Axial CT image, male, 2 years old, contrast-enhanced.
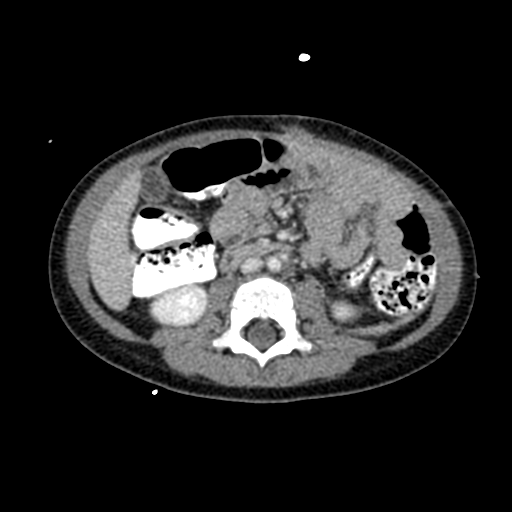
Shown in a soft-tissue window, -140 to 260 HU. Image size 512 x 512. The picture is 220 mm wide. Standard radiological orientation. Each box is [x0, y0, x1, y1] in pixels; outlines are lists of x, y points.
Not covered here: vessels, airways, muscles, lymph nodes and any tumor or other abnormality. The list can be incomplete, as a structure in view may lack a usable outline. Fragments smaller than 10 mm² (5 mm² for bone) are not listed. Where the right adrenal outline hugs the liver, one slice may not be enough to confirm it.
Anatomy:
| Structure | Location |
|---|---|
| Liver | outline 135,170 140,172 138,199 129,216 126,233 131,297 123,310 115,311 102,300 90,278 88,239 102,204 116,186; 8.5 cm² |
| Large intestine | outline 145,204 175,208 210,230 216,243 215,278 182,283 149,298 134,297 129,228 134,212; outline 238,135 279,138 287,144 287,149 279,160 231,181 224,193 215,199 191,201 171,192 157,162 163,155 177,147; outline 369,249 373,250 379,263 391,271 402,268 409,252 416,256 429,252 436,254 435,287 431,298 420,310 410,315 388,315 380,312 371,301 367,278 354,295 346,295 339,289 337,281 340,275 360,262; [411, 200, 422, 210]; 30.2 cm² |
| Gallbladder | [140, 167, 167, 203]; 1.5 cm² |
| Right kidney | [149, 283, 207, 326]; 3.6 cm² |
| Small intestine | outline 291,140 342,152 384,168 402,179 414,194 409,203 410,209 423,211 429,220 433,248 419,255 408,250 399,269 385,267 371,245 365,248 356,263 343,269 333,267 328,259 318,267 308,265 297,249 309,239 299,215 312,191 309,188 279,194 272,200 265,215 272,231 224,247 212,232 210,221 229,185 278,162; 31.2 cm² |
| Duodenum | outline 264,242 292,244 295,248 290,253 279,250 272,250 263,255 248,257 243,260 236,270 232,273 223,273 220,270 219,262 223,254 227,250; 2.0 cm² |
| Left kidney | [330, 301, 361, 321] |
| Bones | outline 262,277 279,282 289,290 292,309 295,312 295,329 300,338 311,346 309,349 295,347 288,353 268,358 263,365 260,365 256,358 246,353 236,353 227,345 217,346 213,342 221,338 231,326 232,302 239,287 with a hole 259,315 275,319 285,330 285,336 262,354 239,334 243,325 |
| Skin surface | outline 276,114 312,116 358,130 407,157 449,197 468,228 477,264 477,284 471,311 452,345 427,366 392,383 348,395 281,403 234,402 178,393 124,372 92,353 62,320 52,297 48,273 52,232 64,202 77,183 107,156 160,130 208,117 |